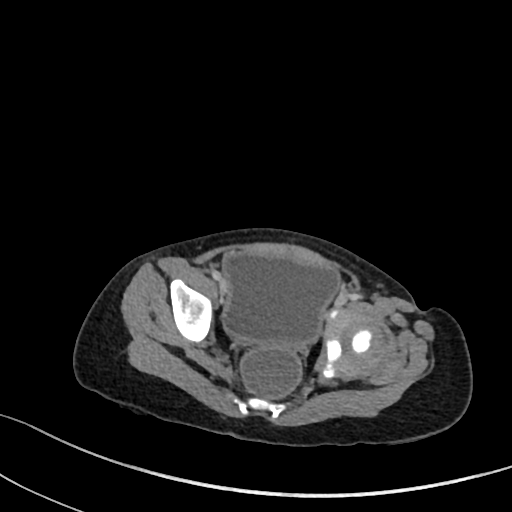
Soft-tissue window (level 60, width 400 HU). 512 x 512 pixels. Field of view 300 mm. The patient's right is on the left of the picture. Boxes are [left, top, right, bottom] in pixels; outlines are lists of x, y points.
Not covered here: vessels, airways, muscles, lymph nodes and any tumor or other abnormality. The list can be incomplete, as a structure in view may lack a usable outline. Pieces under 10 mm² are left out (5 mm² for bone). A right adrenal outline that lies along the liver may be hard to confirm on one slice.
CT, axial slice, male, 3 years old, with contrast.
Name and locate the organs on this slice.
- Urinary bladder: outline 235,251 296,257 331,266 338,271 339,288 324,310 321,328 313,343 278,345 252,342 233,337 225,330 222,314 228,282 222,259
- Rectum: outline 260,345 290,348 301,361 302,377 299,383 291,392 281,398 268,399 254,395 247,391 240,378 239,360 241,356 249,348
- Left femoral head: outline 362,329 366,329 371,332 371,338 369,340 370,345 368,349 358,353 354,351 352,347 351,338 357,331
- Other bones: outline 176,280 181,281 189,288 204,296 210,303 211,318 209,328 205,336 200,340 189,339 178,329 174,318 170,291 171,284; [251, 400, 281, 415]; [325, 367, 332, 376]; [328, 341, 340, 361]
- Outer skin contour: outline 241,228 292,230 332,242 392,277 410,294 421,311 437,308 448,313 463,332 471,360 472,391 462,416 440,433 407,443 281,448 162,421 133,407 100,399 78,381 73,368 78,332 98,295 126,264 162,246